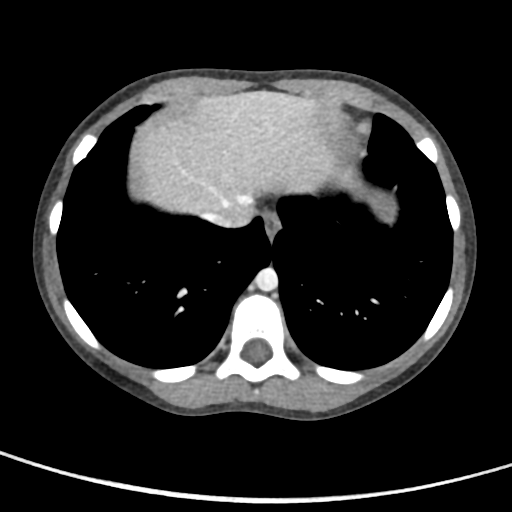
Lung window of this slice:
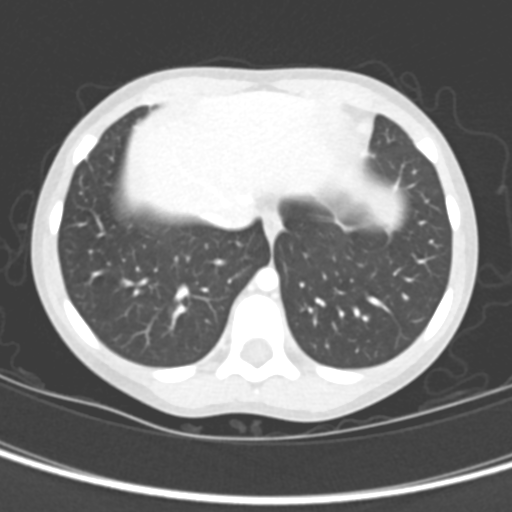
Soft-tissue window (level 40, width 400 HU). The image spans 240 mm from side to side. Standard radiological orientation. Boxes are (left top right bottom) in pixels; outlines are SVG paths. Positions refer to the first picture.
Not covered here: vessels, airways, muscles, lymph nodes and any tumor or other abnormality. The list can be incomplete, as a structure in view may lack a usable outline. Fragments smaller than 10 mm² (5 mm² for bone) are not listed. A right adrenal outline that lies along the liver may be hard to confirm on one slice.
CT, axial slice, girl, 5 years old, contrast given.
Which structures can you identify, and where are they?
[{"structure": "vertebral canal", "location": ["(244 339 271 362)"]},
{"structure": "right lung", "location": ["outline M140 106L154 108L133 126L129 136L121 178L125 203L132 210H148L160 218L200 220L226 230L245 228L258 218L267 239V264L256 271L235 298L217 342L198 361L176 367H149L111 351L72 304L58 260V231L74 169L88 156L111 124Z with a hole M183 285L188 288V294L178 301L175 293Z with a hole M180 303L186 310L172 323L171 315Z"]},
{"structure": "left lung", "location": ["outline M378 114L400 126L435 167L451 227V267L447 286L431 318L406 349L372 367L340 369L315 361L298 346L286 320L274 261L270 259L266 263L264 260V245L267 242L271 248L284 228L278 208L287 198L311 199L322 204L333 213V221L344 230L351 228L338 217L351 211L362 212L370 224L380 226L388 234L400 223L404 204L398 182L385 185L366 170V160L371 154L369 142L374 118Z"]},
{"structure": "heart", "location": ["(321 110 358 154)"]},
{"structure": "esophagus", "location": ["(264 213 278 236)"]},
{"structure": "liver", "location": ["outline M243 92L323 98L339 103L318 118L319 132L334 156L324 182L308 192L256 195L252 199L255 204L252 217L240 225H226L195 213L169 210L152 203L144 194L138 174V157L146 135L161 121L184 116L200 102Z"]},
{"structure": "bone", "location": ["(49 202 61 233)", "outline M66 301L72 306L92 334L97 343L96 347L86 342L74 329L66 314L64 306Z", "(73 135 95 163)", "(154 366 194 382)", "outline M254 295L270 299L279 311L283 329V352L298 372V376L294 379L277 373L257 381L248 380L238 373H231L222 378L216 374L231 350L236 309L243 300Z with a hole M251 337L265 338L273 350V357L259 368L253 367L238 356L244 342Z", "(317 367 361 384)", "(417 138 437 161)", "outline M449 290H451L452 292V300L447 315L436 332L427 339L425 337V334L428 326L444 296Z", "(446 196 459 229)"]},
{"structure": "body surface (skin)", "location": ["outline M187 68L322 69L357 74L401 95L428 119L442 137L469 197L476 238L475 268L465 308L451 336L438 354L409 381L367 405L324 419L295 420L248 412L181 415L151 405L110 382L89 366L61 335L41 297L33 264L35 218L48 176L70 135L105 100L144 77Z"]}]